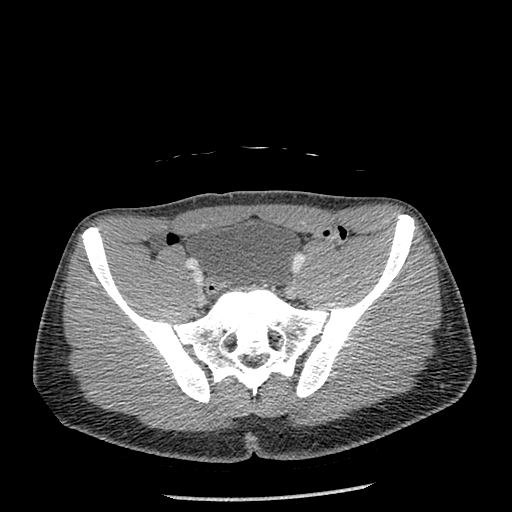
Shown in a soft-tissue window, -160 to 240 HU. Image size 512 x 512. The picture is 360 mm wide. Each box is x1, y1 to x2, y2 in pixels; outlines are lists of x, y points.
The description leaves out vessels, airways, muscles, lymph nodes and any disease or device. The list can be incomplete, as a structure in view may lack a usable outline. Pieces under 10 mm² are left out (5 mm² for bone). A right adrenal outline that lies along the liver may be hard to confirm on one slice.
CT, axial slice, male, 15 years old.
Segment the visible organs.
Small bowel: x1=150 y1=231 x2=185 y2=251; area 2.5 cm². Large bowel at x1=205 y1=278 x2=222 y2=297; x1=311 y1=224 x2=349 y2=242; area 3.9 cm². Bladder at outline [243, 221, 279, 226, 299, 237, 287, 281, 278, 285, 225, 283, 210, 275, 187, 251, 186, 241, 191, 236]; area 27.8 cm². Bone at outline [401, 215, 409, 216, 414, 225, 402, 266, 358, 318, 324, 382, 304, 397, 298, 395, 297, 387, 304, 365, 321, 339, 320, 333, 310, 339, 296, 358, 290, 375, 272, 371, 255, 392, 233, 374, 216, 381, 208, 365, 196, 355, 194, 347, 185, 343, 183, 349, 201, 369, 209, 387, 206, 401, 189, 396, 146, 334, 103, 287, 92, 269, 82, 236, 89, 228, 97, 229, 113, 282, 133, 311, 143, 318, 173, 326, 199, 320, 229, 292, 267, 290, 294, 308, 320, 310, 328, 314, 336, 307, 351, 307, 379, 281] with a hole [269, 328, 285, 334, 284, 340, 276, 345, 276, 351, 267, 342] with a hole [231, 332, 236, 334, 238, 344, 229, 354, 219, 347, 219, 342] with a hole [243, 353, 255, 360, 265, 353, 270, 357, 265, 364, 252, 369, 239, 361]. Body surface (skin): outline [240, 190, 381, 196, 400, 200, 417, 210, 437, 240, 467, 315, 476, 368, 465, 392, 445, 409, 376, 441, 341, 453, 299, 461, 252, 457, 221, 465, 157, 457, 101, 441, 66, 425, 36, 386, 32, 368, 42, 311, 75, 228, 86, 217, 101, 210, 155, 206, 199, 194].